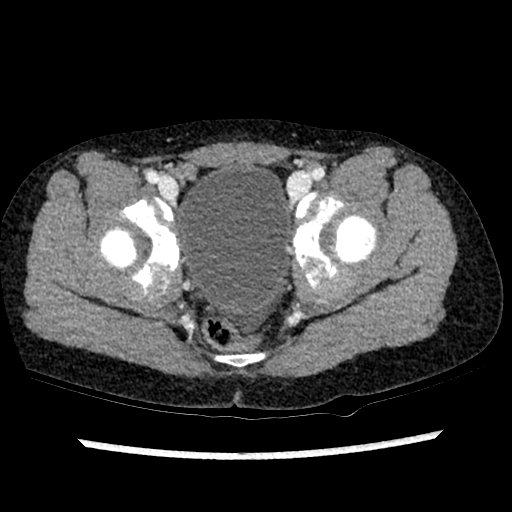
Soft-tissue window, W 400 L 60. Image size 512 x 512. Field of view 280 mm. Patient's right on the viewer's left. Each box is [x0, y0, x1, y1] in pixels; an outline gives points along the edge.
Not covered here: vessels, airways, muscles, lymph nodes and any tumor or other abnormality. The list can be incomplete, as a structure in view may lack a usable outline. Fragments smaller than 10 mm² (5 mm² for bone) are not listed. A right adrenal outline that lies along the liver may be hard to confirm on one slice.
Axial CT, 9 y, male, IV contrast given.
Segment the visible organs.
[{"structure": "small intestine", "location": ["[167, 160, 199, 187]"]},
{"structure": "urinary bladder", "location": ["outline 236,163 262,166 277,175 290,221 289,257 281,285 262,306 241,314 219,309 200,291 188,270 178,227 178,209 187,191 208,173"]},
{"structure": "rectum", "location": ["[201, 314, 263, 353]"]},
{"structure": "right femoral head", "location": ["[98, 228, 138, 269]"]},
{"structure": "left femoral head", "location": ["[335, 215, 376, 262]"]},
{"structure": "other bones", "location": ["outline 140,200 144,200 151,206 158,222 174,234 179,251 176,267 171,269 167,265 156,265 152,272 151,282 145,288 133,277 148,261 153,243 144,230 123,214 123,210 126,207", "[161, 205, 172, 220]", "[217, 354, 262, 365]", "outline 329,198 339,201 341,206 322,225 319,231 318,244 321,252 329,259 336,270 331,276 327,273 321,262 316,258 309,257 302,265 300,264 296,258 294,246 294,237 298,228 302,224 313,219 318,212 320,203", "[296, 193, 314, 217]", "[307, 270, 317, 285]"]},
{"structure": "skin surface", "location": ["outline 236,118 272,119 320,128 372,132 395,140 445,168 473,204 499,269 503,303 499,325 490,342 467,362 425,381 375,395 344,397 319,407 295,411 185,409 154,405 71,385 32,370 24,361 14,338 1,298 0,272 1,216 25,178 47,159 92,138 198,120"]}]